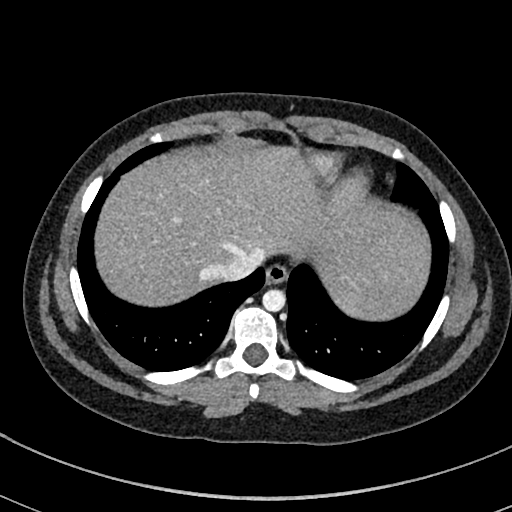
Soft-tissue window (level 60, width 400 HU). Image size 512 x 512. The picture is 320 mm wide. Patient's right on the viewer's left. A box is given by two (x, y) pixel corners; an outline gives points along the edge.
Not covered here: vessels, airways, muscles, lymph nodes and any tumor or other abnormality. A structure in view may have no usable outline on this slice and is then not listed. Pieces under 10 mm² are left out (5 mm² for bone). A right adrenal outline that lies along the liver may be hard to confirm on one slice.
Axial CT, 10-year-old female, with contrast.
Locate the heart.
Outline (305, 146) (353, 151) (361, 154) (370, 162) (375, 170) (376, 181) (357, 207) (343, 214) (334, 213) (327, 207) (316, 176) (302, 151).
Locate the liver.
Outline (274, 146) (290, 146) (300, 152) (331, 214) (344, 216) (371, 204) (408, 209) (420, 219) (429, 237) (430, 267) (420, 295) (408, 310) (386, 320) (361, 319) (357, 316) (356, 304) (350, 298) (332, 296) (328, 292) (313, 260) (297, 258) (286, 252) (270, 254) (239, 279) (214, 283) (181, 301) (162, 306) (128, 301) (106, 286) (96, 265) (95, 232) (104, 202) (127, 172) (160, 156) (198, 151) (243, 152).
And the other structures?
Right lung: outline (162, 143) (169, 145) (119, 175) (99, 207) (91, 245) (95, 271) (105, 289) (114, 298) (138, 308) (169, 308) (215, 286) (243, 280) (258, 269) (263, 271) (263, 284) (233, 310) (217, 346) (196, 363) (168, 371) (149, 369) (135, 363) (106, 338) (88, 308) (78, 270) (82, 226) (102, 185) (133, 154) (147, 146)
Spinal canal: (244, 343)-(266, 366)
Esophagus: (265, 263)-(288, 284)
Left lung: outline (399, 164) (406, 166) (425, 185) (439, 211) (447, 237) (447, 270) (441, 296) (421, 336) (398, 361) (366, 377) (347, 379) (329, 375) (307, 363) (288, 338) (288, 279) (295, 268) (306, 266) (339, 312) (356, 322) (385, 324) (405, 316) (416, 307) (430, 281) (434, 249) (430, 230) (420, 209) (392, 197)
Spleen: outline (338, 297) (345, 298) (354, 305) (355, 314) (352, 317) (345, 314) (335, 304) (333, 300)
Bones: outline (73, 268) (77, 273) (83, 298) (85, 301) (87, 310) (87, 321) (81, 315) (76, 305) (72, 289) (70, 286) (70, 272); outline (99, 177) (101, 178) (99, 188) (87, 210) (83, 211) (81, 208) (83, 195) (88, 186) (96, 178); (145, 368)-(200, 384); (151, 134)-(161, 141); outline (247, 308) (259, 308) (273, 318) (276, 331) (275, 352) (281, 360) (289, 360) (293, 364) (295, 372) (291, 379) (286, 379) (273, 372) (260, 374) (241, 371) (234, 371) (223, 377) (218, 377) (215, 371) (217, 362) (223, 358) (229, 358) (236, 348) (235, 328) (233, 325) (235, 315) (237, 312) with a hole (252, 342) (261, 343) (269, 353) (267, 359) (256, 368) (247, 364) (241, 356) (244, 349); (249, 384)-(258, 397); outline (298, 362) (306, 370) (313, 370) (327, 376) (342, 380) (354, 386) (355, 389) (348, 392) (338, 392) (331, 390) (301, 373) (298, 367); (393, 149)-(402, 157); outline (444, 297) (447, 297) (449, 300) (445, 316) (432, 338) (422, 347) (425, 332); outline (442, 202) (444, 202) (448, 206) (453, 216) (455, 225) (455, 235) (452, 241) (448, 236) (440, 212) (440, 204)
Skin surface: outline (221, 92) (317, 96) (381, 108) (420, 130) (461, 174) (497, 229) (510, 255) (511, 266) (510, 331) (489, 369) (461, 400) (407, 429) (352, 443) (220, 443) (160, 437) (116, 423) (78, 403) (46, 372) (26, 330) (22, 289) (32, 239) (56, 189) (88, 147) (120, 121) (166, 100)